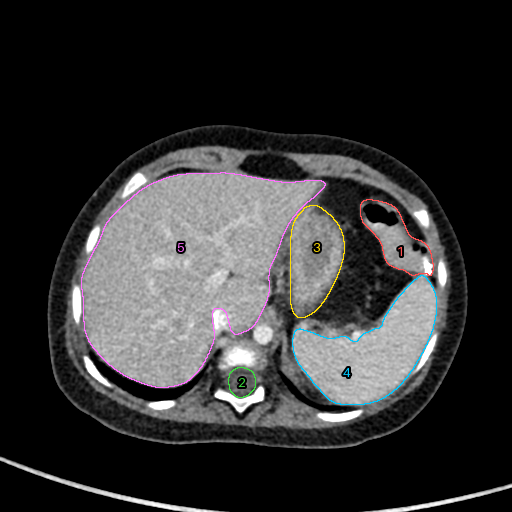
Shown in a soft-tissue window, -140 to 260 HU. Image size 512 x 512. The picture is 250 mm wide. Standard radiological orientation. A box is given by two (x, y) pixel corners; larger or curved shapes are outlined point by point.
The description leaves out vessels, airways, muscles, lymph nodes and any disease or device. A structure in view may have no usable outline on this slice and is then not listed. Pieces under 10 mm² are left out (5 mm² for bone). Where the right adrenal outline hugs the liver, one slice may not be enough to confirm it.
Axial CT image, 3-year-old boy, contrast given.
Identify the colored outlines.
1: small intestine
2: spinal canal
3: stomach
4: spleen
5: liver
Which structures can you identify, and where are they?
Liver: outline (220, 172) (282, 182) (321, 180) (325, 185) (288, 224) (269, 269) (267, 300) (255, 324) (234, 334) (226, 313) (215, 308) (212, 312) (213, 343) (202, 366) (189, 380) (174, 386) (155, 387) (131, 379) (109, 365) (88, 341) (81, 289) (84, 268) (106, 222) (139, 190) (177, 174)
Spinal canal: outline (237, 367) (244, 367) (251, 370) (255, 377) (254, 389) (248, 395) (243, 397) (235, 396) (229, 389) (229, 373)
Left adrenal gland: (281, 330)-(288, 363)
Stomach: outline (309, 205) (321, 207) (337, 222) (343, 235) (344, 253) (337, 277) (324, 301) (311, 314) (297, 317) (290, 304) (290, 236) (295, 218)
Spleen: outline (420, 275) (425, 276) (433, 287) (436, 315) (427, 344) (408, 376) (396, 389) (377, 401) (340, 404) (329, 400) (298, 364) (292, 346) (294, 331) (300, 328) (327, 338) (346, 336) (356, 341) (363, 333) (382, 324) (397, 297)
Left kidney: (294, 374)-(302, 385)
Small intestine: outline (366, 199) (386, 202) (397, 209) (408, 233) (428, 246) (433, 263) (431, 275) (426, 273) (411, 275) (386, 262) (379, 240) (362, 222) (360, 216) (360, 204)
Skeleton: (72, 287)-(81, 322); outline (84, 357) (87, 357) (90, 360) (99, 374) (109, 385) (102, 383) (88, 371); (86, 227)-(99, 251); (122, 173)-(146, 196); (149, 401)-(174, 409); outline (259, 387) (263, 389) (262, 399) (250, 403) (241, 411) (238, 411) (228, 400) (221, 399) (216, 397) (215, 395) (220, 390) (223, 392) (227, 392) (238, 399) (241, 399) (251, 396); (225, 347)-(254, 365); (318, 410)-(361, 421); (414, 210)-(428, 226); outline (434, 335) (436, 337) (432, 350) (424, 363) (417, 369) (421, 357) (429, 341); (438, 262)-(446, 285)
Outer skin contour: outline (221, 124) (278, 132) (325, 134) (367, 144) (391, 155) (415, 172) (445, 212) (459, 242) (466, 272) (467, 311) (463, 333) (449, 369) (434, 395) (413, 419) (396, 431) (359, 445) (334, 449) (239, 443) (158, 443) (124, 435) (101, 425) (71, 403) (58, 386) (48, 345) (48, 293) (58, 253) (77, 214) (102, 181) (137, 150) (181, 130)